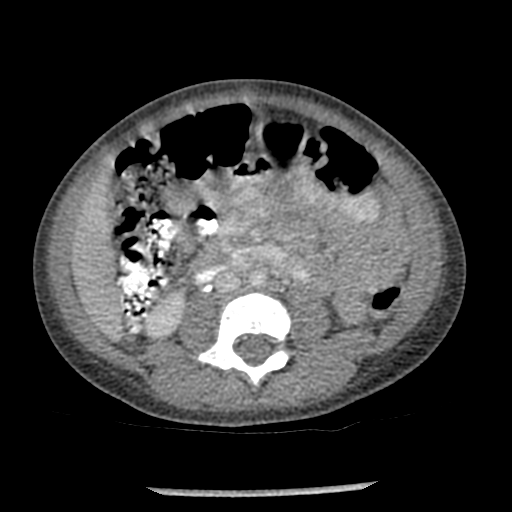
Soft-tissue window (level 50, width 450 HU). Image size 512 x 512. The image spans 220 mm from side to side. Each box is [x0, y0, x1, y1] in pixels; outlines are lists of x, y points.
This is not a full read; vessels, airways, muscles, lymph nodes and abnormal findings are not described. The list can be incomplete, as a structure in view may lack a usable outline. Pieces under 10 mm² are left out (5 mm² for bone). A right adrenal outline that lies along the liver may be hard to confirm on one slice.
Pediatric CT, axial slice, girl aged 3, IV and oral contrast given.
On this slice:
Liver: outline 105,169 108,227 122,324 119,341 104,335 88,317 78,295 72,265 72,244 80,212 96,178
Large intestine: outline 234,102 247,102 268,114 288,120 339,128 373,153 380,165 379,174 366,192 355,196 337,195 320,186 302,155 284,172 257,149 236,165 209,177 168,183 161,196 162,205 167,210 185,212 203,201 217,209 220,222 145,313 140,332 128,334 110,225 112,160 130,143 178,118; [368, 282, 404, 318]
Right kidney: [144, 291, 186, 338]
Small intestine: outline 258,154 282,174 287,174 302,158 319,188 336,198 364,196 380,178 399,198 411,250 407,275 403,280 392,279 370,290 365,305 366,317 362,322 351,325 340,317 334,306 333,292 319,298 309,295 308,289 316,276 315,265 277,239 244,243 201,265 193,264 196,253 220,227 222,214 205,197 199,197 185,209 168,208 163,200 167,186 207,180
Duodenum: outline 262,242 277,244 307,261 314,269 310,282 306,285 298,285 273,267 261,264 241,273 225,270 200,286 195,286 191,283 191,277 197,269 221,260 239,248
Skeleton: outline 251,293 260,293 278,301 290,320 289,329 282,340 267,333 245,332 233,341 232,350 252,367 261,365 278,351 287,354 287,360 282,367 266,372 256,384 242,370 234,367 223,369 198,359 200,354 216,343 225,307 234,299
Outer skin contour: outline 227,79 270,79 301,84 327,93 367,116 408,149 431,175 451,208 461,236 465,255 463,296 455,319 438,346 416,368 391,385 316,418 253,427 214,427 152,417 105,393 80,375 55,347 38,309 33,283 36,235 50,198 76,160 107,130 141,106 187,86